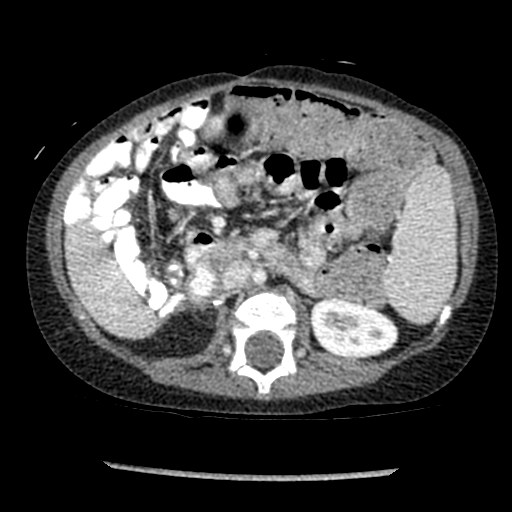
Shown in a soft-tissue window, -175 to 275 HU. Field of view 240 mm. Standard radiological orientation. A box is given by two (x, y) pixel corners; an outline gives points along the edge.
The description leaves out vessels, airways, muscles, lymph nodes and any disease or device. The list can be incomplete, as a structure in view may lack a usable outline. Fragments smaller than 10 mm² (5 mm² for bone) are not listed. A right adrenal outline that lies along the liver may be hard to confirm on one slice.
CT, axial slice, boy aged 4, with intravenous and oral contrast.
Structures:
- Small bowel: outline (205, 95) (210, 97) (210, 109) (195, 131) (203, 142) (221, 142) (240, 153) (251, 150) (261, 150) (266, 154) (280, 152) (298, 162) (338, 157) (354, 169) (345, 192) (343, 211) (359, 220) (365, 227) (365, 233) (345, 248) (327, 253) (312, 277) (314, 297) (299, 289) (281, 265) (259, 251) (249, 249) (224, 266) (220, 282) (227, 297) (222, 303) (193, 303) (186, 291) (183, 308) (160, 318) (134, 287) (91, 219) (64, 225) (64, 206) (75, 182) (104, 146) (166, 110) with a hole (176, 124) (177, 136) (170, 150) (171, 162) (159, 175) (165, 195) (174, 203) (229, 208) (241, 204) (234, 189) (241, 183) (264, 183) (277, 195) (292, 189) (316, 212) (313, 219) (298, 231) (297, 255) (277, 243) (278, 230) (264, 229) (246, 240) (227, 241) (204, 230) (190, 229) (183, 251) (189, 267) (187, 281) (179, 260) (166, 260) (153, 266) (145, 263) (131, 203) (140, 190) (140, 173)
- Liver: outline (84, 222) (90, 222) (95, 227) (127, 284) (153, 313) (155, 327) (149, 335) (135, 339) (109, 331) (92, 317) (78, 297) (68, 271) (65, 231) (71, 225)
- Stomach: (224, 109)-(250, 137)
- Large bowel: outline (233, 84) (290, 86) (318, 92) (397, 119) (433, 145) (437, 163) (419, 167) (407, 185) (385, 258) (386, 300) (381, 309) (338, 295) (319, 297) (314, 289) (317, 272) (367, 234) (365, 223) (346, 211) (348, 192) (357, 170) (345, 157) (334, 154) (299, 160) (284, 149) (270, 152) (256, 147) (243, 149) (241, 146) (251, 132) (253, 111) (248, 107) (226, 107) (226, 92)
- Vertebral canal: (246, 335)-(281, 368)
- Left kidney: outline (324, 300) (346, 301) (379, 312) (395, 328) (396, 336) (393, 343) (383, 351) (364, 357) (345, 357) (332, 353) (319, 342) (311, 323) (314, 306)
- Spleen: outline (433, 165) (447, 170) (451, 185) (456, 243) (455, 278) (451, 292) (438, 313) (427, 323) (415, 323) (392, 306) (387, 283) (388, 259) (410, 186) (423, 169)
- Bone: (79, 312)-(85, 319); outline (266, 292) (283, 296) (294, 311) (295, 322) (288, 323) (283, 328) (294, 331) (291, 353) (295, 371) (277, 377) (270, 384) (269, 390) (261, 393) (255, 380) (238, 374) (236, 370) (231, 370) (230, 366) (236, 352) (236, 337) (233, 329) (236, 326) (238, 328) (248, 326) (236, 316) (235, 312) (247, 299) with a hole (262, 329) (276, 333) (285, 349) (281, 363) (265, 375) (245, 364) (243, 349) (246, 339); (440, 306)-(450, 323)
- Body surface (skin): outline (281, 64) (344, 72) (377, 84) (432, 113) (462, 140) (487, 188) (497, 237) (494, 306) (477, 349) (452, 380) (416, 401) (305, 415) (237, 415) (169, 409) (125, 401) (95, 389) (72, 373) (54, 354) (40, 331) (30, 302) (26, 273) (28, 221) (46, 177) (89, 129) (162, 85) (207, 73) (243, 76)